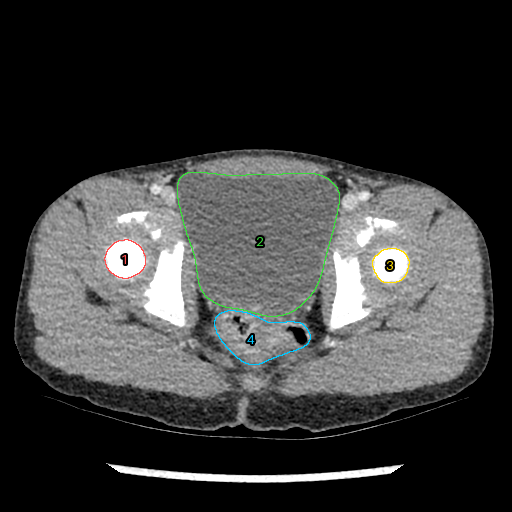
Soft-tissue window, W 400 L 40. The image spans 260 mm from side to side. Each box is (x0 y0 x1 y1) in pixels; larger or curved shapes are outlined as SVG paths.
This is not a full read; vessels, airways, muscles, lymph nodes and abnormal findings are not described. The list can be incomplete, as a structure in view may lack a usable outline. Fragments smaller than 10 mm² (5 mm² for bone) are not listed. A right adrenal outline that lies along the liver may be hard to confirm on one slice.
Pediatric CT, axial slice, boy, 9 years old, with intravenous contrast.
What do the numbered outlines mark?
1: right femoral head
2: urinary bladder
3: left femoral head
4: rectum
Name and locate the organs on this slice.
Right femoral head at (104 239 145 278). Urinary bladder at outline M187 172L226 175L315 173L328 178L337 187L339 204L323 269L314 291L299 307L283 315L266 316L219 305L204 295L198 283L195 259L177 198L178 180Z. The rectum is at outline M227 310L247 312L268 322H300L307 328L310 339L303 347L262 363H245L225 346L216 333L215 317Z. Left femoral head at (372 248 409 282). Other bones at (119 212 145 222); (145 243 184 325); (152 230 160 237); (330 254 367 327); outline M368 218L390 220L394 223V225L390 229L376 227L373 230V233L367 242L363 245H360L356 240V236L360 231L367 227Z. Skin surface: outline M249 148L305 152L408 176L438 189L469 215L487 248L493 296L491 348L482 371L471 384L435 403L329 431H201L110 411L64 395L29 368L16 342V305L28 241L47 207L76 183L101 172L208 152Z.